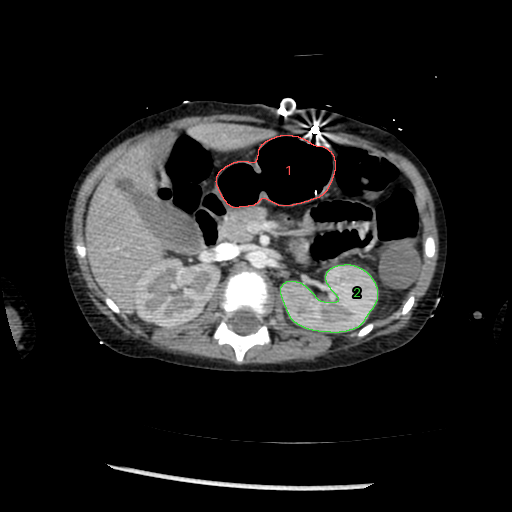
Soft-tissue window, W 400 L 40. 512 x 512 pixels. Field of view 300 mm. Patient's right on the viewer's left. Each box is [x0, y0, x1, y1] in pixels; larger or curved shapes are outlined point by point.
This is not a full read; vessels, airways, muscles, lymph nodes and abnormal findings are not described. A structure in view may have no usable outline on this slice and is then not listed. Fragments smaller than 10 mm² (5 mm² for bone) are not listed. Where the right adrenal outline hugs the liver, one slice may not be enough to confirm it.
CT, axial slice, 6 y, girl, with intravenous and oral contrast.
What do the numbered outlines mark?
1: stomach
2: left kidney
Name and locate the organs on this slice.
Spinal canal: [230, 310, 258, 332]
Liver: outline 163,129 172,129 177,134 155,173 153,189 144,189 124,177 115,180 116,187 126,197 145,229 163,245 162,255 138,272 132,292 133,308 129,313 107,296 94,276 86,249 86,216 94,189 115,159 134,141; [187, 122, 276, 150]
Gallbladder: outline 118,179 126,180 151,193 190,217 198,228 202,249 196,254 184,255 168,248 164,241 150,229 132,201 117,184
Stomach: outline 280,135 298,136 331,151 335,170 327,190 319,197 292,205 278,205 265,198 248,206 232,207 227,204 216,185 218,172 233,162 254,162 261,144
Pancreas: outline 262,206 267,210 267,216 263,220 249,218 245,223 246,230 253,236 252,239 242,243 228,241 224,239 221,234 220,225 222,221 228,219 231,209; [288, 239, 309, 264]
Duodenum: outline 210,190 216,191 221,200 228,207 228,211 219,221 217,242 213,245 206,245 203,241 202,233 194,217 194,214 200,206 205,194
Small intestine: [277, 213, 297, 227]; outline 334,197 359,202 371,208 374,246 369,250 329,262 312,263 301,241 302,217 318,202
Large intestine: outline 183,134 207,148 214,159 211,176 202,186 201,198 191,213 164,199 157,192 157,183 162,176 164,163 177,138; outline 342,145 366,148 386,158 397,166 399,170 398,177 384,191 368,199 360,199 344,193 335,183 337,150; outline 400,186 406,186 415,198 419,211 421,238 417,244 420,257 417,275 409,286 397,290 388,286 379,273 378,260 382,250 377,241 374,208
Right kidney: outline 168,257 177,259 185,267 208,264 220,271 217,284 203,309 191,319 173,326 163,326 144,320 135,306 136,285 142,271
Left kidney: outline 344,264 354,265 366,271 377,287 377,300 364,321 358,327 339,332 312,330 294,322 280,294 282,284 286,281 300,282 319,300 335,302 338,298 326,283 325,275 330,268
Bones: [77, 246, 85, 256]; [106, 299, 118, 311]; outline 223,322 230,331 238,336 243,337 256,333 259,329 264,326 267,331 268,341 262,344 253,345 243,354 241,360 238,360 236,357 236,352 233,347 227,343 220,344 214,336 217,329; [224, 272, 266, 312]; [359, 324, 372, 335]; [402, 297, 413, 313]; [425, 238, 434, 256]
Skin surface: outline 3,288 13,289 25,301 33,317 33,321 35,324 35,337 32,344 28,348 25,349 19,346 14,338 12,328 8,319 6,306 1,297 1,290; outline 194,100 244,105 292,102 307,108 328,110 388,130 423,165 443,208 447,253 437,306 406,343 343,367 270,373 261,370 219,371 132,357 115,351 96,336 72,292 64,261 64,222 74,185 92,157 127,126 151,114